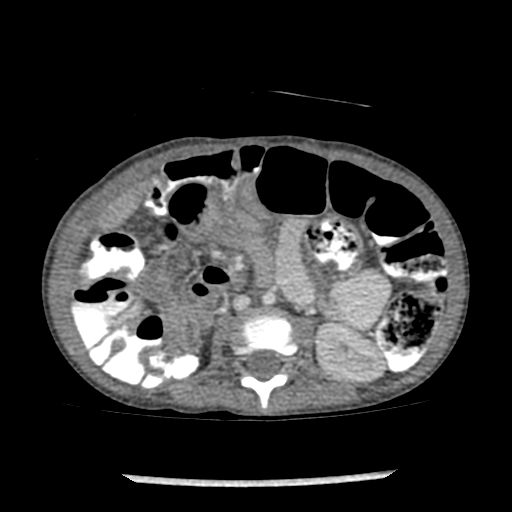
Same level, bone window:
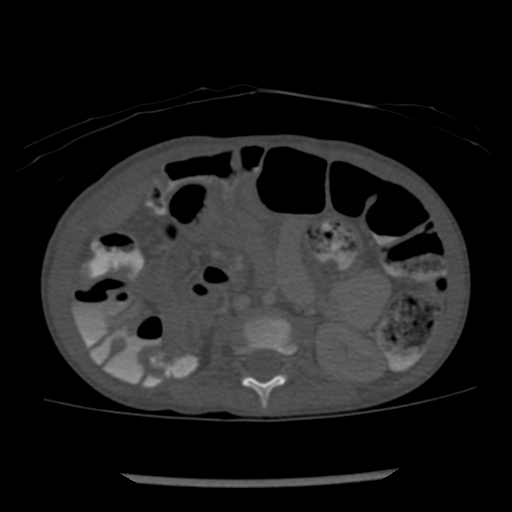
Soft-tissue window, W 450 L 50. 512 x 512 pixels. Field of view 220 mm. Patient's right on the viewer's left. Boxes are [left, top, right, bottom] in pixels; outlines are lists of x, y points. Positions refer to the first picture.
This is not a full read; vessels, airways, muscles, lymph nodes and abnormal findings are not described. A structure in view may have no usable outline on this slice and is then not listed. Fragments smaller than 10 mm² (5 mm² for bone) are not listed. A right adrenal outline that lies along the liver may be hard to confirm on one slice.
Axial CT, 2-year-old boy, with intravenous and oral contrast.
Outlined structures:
Spinal canal: [246, 353, 280, 379]
Liver: outline 144,181 146,183 146,186 143,197 134,211 119,225 108,230 101,229 98,225 98,216 101,211 124,189
Small intestine: outline 191,181 214,188 222,204 234,204 247,196 274,218 306,219 299,251 306,265 323,278 343,282 368,268 377,269 391,285 391,292 376,320 364,331 341,321 296,311 275,289 259,293 240,291 231,297 227,311 210,329 199,352 186,350 172,358 164,355 166,328 159,311 148,310 115,325 114,322 137,300 134,285 152,256 154,229 162,218 167,217 168,197 177,186
Large intestine: outline 259,142 288,142 313,152 354,161 404,184 426,204 445,244 448,287 443,313 425,353 415,366 402,373 387,367 385,356 375,340 375,329 394,286 367,252 359,268 348,277 322,275 308,264 302,247 304,231 314,217 275,216 247,193 236,201 224,202 216,186 192,179 179,183 169,192 166,214 159,217 152,228 150,254 132,286 135,300 111,324 117,328 146,314 157,313 164,328 161,354 168,360 175,360 186,353 195,354 199,358 199,368 184,379 157,388 131,385 108,375 93,363 86,352 70,308 69,286 86,242 94,234 122,226 135,213 145,197 150,174 161,160 223,146
Left kidney: outline 329,322 344,324 370,340 383,356 385,364 383,374 366,382 347,382 334,379 326,374 321,369 316,355 315,338 321,326
Bones: [238, 316, 296, 355]; outline 278,374 285,375 286,380 282,385 274,387 269,392 267,404 265,407 262,406 260,396 257,392 253,388 243,385 241,382 242,379 246,376 251,376 260,382 266,382
Skin surface: outline 259,134 297,134 333,139 334,142 368,150 406,169 437,197 457,227 469,272 467,309 455,344 443,362 414,389 383,403 327,417 262,421 220,412 178,413 140,409 107,397 81,377 66,360 52,336 44,313 42,268 60,219 89,186 138,152 186,138 187,135 229,137